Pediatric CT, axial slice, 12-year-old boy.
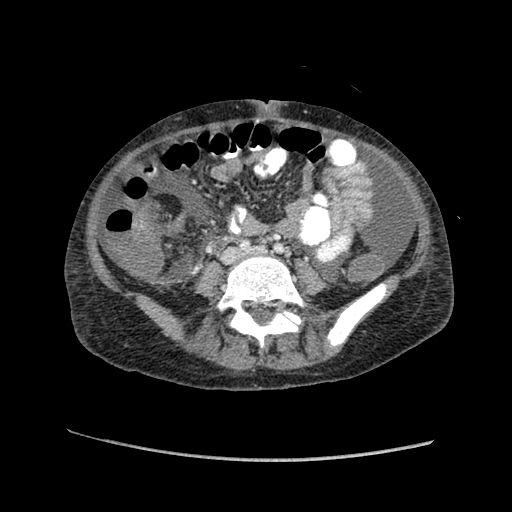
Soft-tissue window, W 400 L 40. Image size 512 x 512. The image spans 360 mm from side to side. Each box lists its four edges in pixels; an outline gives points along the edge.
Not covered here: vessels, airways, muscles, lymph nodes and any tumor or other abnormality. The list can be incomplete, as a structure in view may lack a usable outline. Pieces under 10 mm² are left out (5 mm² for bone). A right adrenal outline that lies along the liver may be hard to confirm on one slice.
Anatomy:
The large bowel is at outline (117, 205) (125, 205) (138, 211) (156, 233) (164, 260) (163, 267) (156, 274) (142, 276) (133, 273) (110, 249) (104, 234) (103, 215) (105, 211); left=347, top=254, right=385, bottom=283; area 19.4 cm². Small bowel: outline (258, 120) (301, 124) (347, 140) (354, 145) (356, 157) (367, 164) (373, 178) (371, 219) (355, 233) (348, 250) (333, 261) (318, 262) (311, 249) (277, 231) (257, 237) (240, 237) (218, 254) (212, 250) (212, 237) (224, 231) (226, 216) (234, 204) (243, 206) (263, 223) (272, 224) (286, 215) (285, 207) (301, 196) (302, 169) (306, 159) (297, 153) (289, 153) (280, 170) (270, 178) (257, 175) (255, 165) (251, 164) (245, 165) (240, 176) (231, 183) (210, 177) (212, 167) (224, 158) (207, 155) (144, 204) (129, 204) (117, 197) (120, 184) (170, 144) (197, 131); left=164, top=210, right=186, bottom=237; area 88.5 cm². The bone is at outline (253, 257) (269, 257) (281, 262) (286, 267) (302, 301) (300, 305) (280, 298) (266, 300) (265, 296) (261, 295) (254, 301) (244, 299) (240, 302) (241, 309) (260, 327) (270, 325) (279, 313) (284, 317) (285, 311) (301, 320) (296, 324) (298, 328) (296, 331) (267, 333) (263, 337) (263, 345) (256, 337) (243, 333) (232, 325) (231, 320) (237, 313) (235, 307) (229, 305) (221, 309) (218, 306) (226, 292) (230, 272) (244, 260); outline (380, 284) (382, 284) (385, 288) (384, 295) (381, 299) (357, 321) (340, 343) (333, 345) (328, 335) (336, 324) (342, 312). Body surface (skin): outline (241, 99) (291, 100) (331, 108) (375, 130) (413, 163) (435, 197) (449, 247) (453, 306) (447, 322) (439, 331) (386, 363) (354, 377) (295, 388) (251, 391) (191, 387) (121, 369) (104, 361) (80, 342) (72, 324) (64, 262) (74, 219) (91, 182) (126, 143) (155, 122) (194, 106).